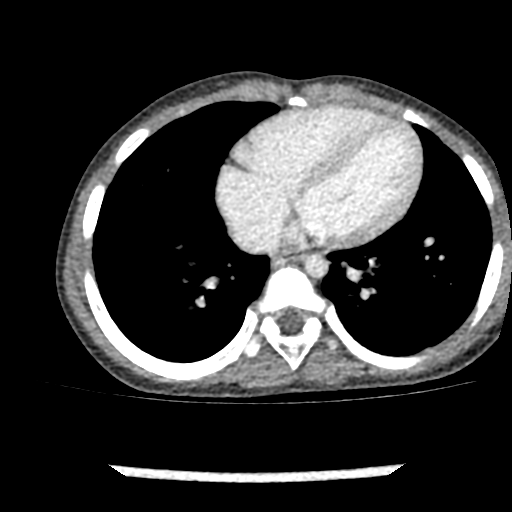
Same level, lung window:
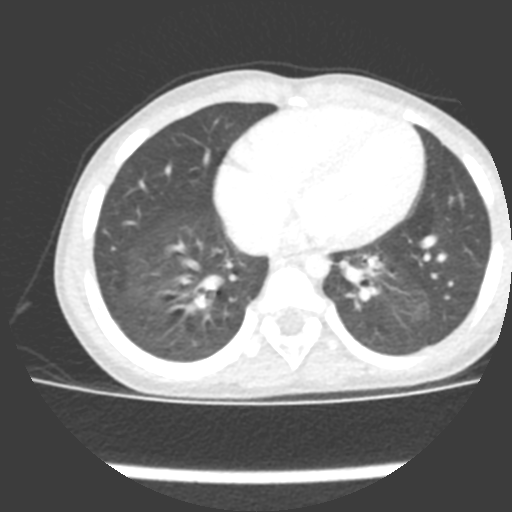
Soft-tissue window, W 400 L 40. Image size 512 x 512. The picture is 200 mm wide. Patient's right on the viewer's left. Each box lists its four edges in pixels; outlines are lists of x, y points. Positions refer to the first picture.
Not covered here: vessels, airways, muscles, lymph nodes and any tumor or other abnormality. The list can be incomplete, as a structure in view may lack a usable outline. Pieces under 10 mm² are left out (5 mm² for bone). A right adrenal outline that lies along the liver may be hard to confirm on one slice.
CT, axial slice, girl, 4 years old, contrast-enhanced.
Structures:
Right lung: outline (221, 102) (267, 102) (277, 107) (231, 144) (217, 168) (213, 183) (213, 204) (225, 235) (240, 252) (266, 257) (269, 266) (257, 296) (245, 307) (243, 320) (235, 334) (206, 357) (174, 361) (157, 357) (139, 347) (113, 319) (96, 278) (94, 233) (104, 197) (120, 167) (136, 149) (171, 122) with a hole (212, 274) (222, 278) (221, 284) (215, 290) (198, 289) (194, 293) (195, 286) with a hole (199, 292) (204, 292) (210, 300) (204, 310) (187, 312) (184, 308) (175, 307) (190, 303)
Heart: outline (326, 106) (372, 110) (396, 118) (412, 130) (421, 151) (421, 167) (411, 201) (393, 223) (359, 243) (261, 248) (242, 242) (227, 226) (216, 199) (218, 179) (229, 154) (249, 132) (274, 116) (301, 108)
Spinal canal: left=279, top=308, right=302, bottom=330
Esophagus: left=282, top=247, right=307, bottom=261
Left lung: outline (417, 126) (428, 130) (465, 167) (489, 217) (491, 247) (479, 292) (465, 318) (432, 345) (404, 355) (389, 355) (363, 345) (354, 337) (342, 322) (335, 303) (322, 290) (322, 283) (333, 264) (330, 258) (333, 252) (353, 250) (373, 242) (400, 222) (412, 207) (424, 179) (425, 167) (424, 146) (415, 129) with a hole (427, 235) (434, 235) (436, 242) (423, 248) (421, 241) with a hole (364, 253) (376, 255) (383, 264) (375, 277) (364, 279) (366, 285) (371, 284) (380, 291) (365, 302) (346, 295) (358, 290) (345, 278) (338, 265) (345, 259) (355, 267) (363, 267) (366, 263)
Bones: outline (98, 185) (103, 187) (103, 196) (94, 228) (90, 236) (85, 237) (83, 232) (83, 216) (90, 194) (93, 189); outline (86, 273) (91, 276) (107, 313) (121, 333) (141, 351) (159, 360) (185, 364) (209, 358) (223, 349) (236, 336) (244, 323) (248, 309) (257, 318) (249, 338) (255, 339) (259, 347) (254, 355) (248, 355) (243, 350) (235, 360) (222, 368) (195, 379) (177, 380) (150, 372) (127, 358) (105, 336) (88, 301) (84, 284); left=116, top=129, right=148, bottom=163; outline (286, 268) (295, 268) (305, 275) (313, 292) (323, 300) (325, 305) (321, 311) (318, 312) (293, 305) (287, 305) (273, 311) (260, 311) (259, 305) (266, 295) (271, 277) (279, 270); outline (268, 316) (273, 319) (279, 329) (279, 335) (283, 337) (295, 337) (302, 334) (303, 327) (308, 318) (314, 317) (319, 321) (321, 326) (318, 336) (296, 368) (292, 369) (284, 357) (274, 348) (266, 336) (260, 331) (263, 320); left=289, top=97, right=306, bottom=106; outline (330, 306) (333, 306) (335, 314) (345, 331) (362, 347) (381, 356) (393, 358) (419, 358) (419, 360) (407, 368) (391, 369) (380, 367) (358, 357) (347, 347) (328, 323) (325, 314); left=403, top=110, right=427, bottom=125; left=464, top=155, right=493, bottom=203; outline (496, 244) (500, 245) (503, 256) (499, 281) (493, 297) (487, 308) (479, 319) (472, 325) (478, 310) (478, 302) (486, 271) (488, 268) (492, 251)
Skin surface: outline (235, 72) (291, 78) (330, 75) (366, 78) (421, 100) (477, 141) (492, 164) (506, 204) (511, 235) (511, 281) (500, 327) (490, 345) (475, 360) (446, 377) (400, 387) (257, 398) (196, 398) (153, 394) (132, 388) (111, 375) (91, 355) (66, 317) (55, 274) (60, 235) (84, 172) (119, 129) (159, 98) (188, 84)